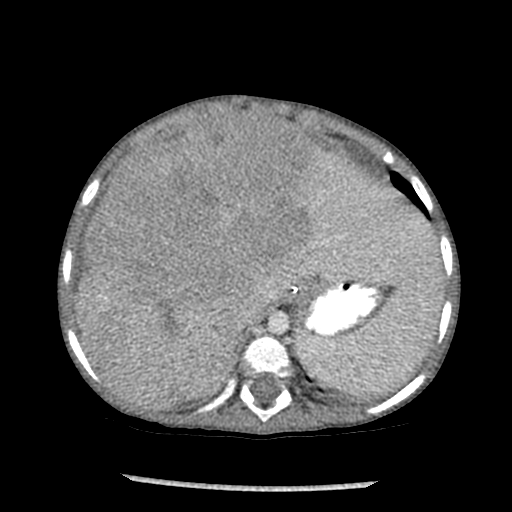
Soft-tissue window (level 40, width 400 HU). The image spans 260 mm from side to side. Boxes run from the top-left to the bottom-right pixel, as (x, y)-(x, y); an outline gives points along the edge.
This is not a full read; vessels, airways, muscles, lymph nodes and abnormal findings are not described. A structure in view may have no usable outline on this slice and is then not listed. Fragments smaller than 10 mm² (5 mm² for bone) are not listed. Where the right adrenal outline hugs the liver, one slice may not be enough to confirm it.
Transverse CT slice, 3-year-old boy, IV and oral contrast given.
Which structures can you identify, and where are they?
Liver at outline (234, 115) (274, 117) (317, 128) (355, 148) (387, 176) (402, 200) (427, 220) (435, 237) (444, 282) (437, 323) (433, 329) (429, 328) (424, 302) (417, 292) (410, 289) (393, 288) (369, 280) (294, 283) (242, 335) (231, 369) (215, 391) (196, 401) (181, 404) (157, 403) (134, 397) (114, 386) (99, 372) (80, 335) (75, 286) (88, 222) (116, 170) (139, 148) (180, 130). Spinal canal at outline (260, 372) (271, 373) (275, 375) (279, 380) (280, 392) (271, 401) (259, 401) (250, 392) (250, 381) (254, 375). Esophagus at outline (296, 285) (306, 285) (309, 288) (310, 294) (307, 301) (304, 304) (297, 307) (292, 307) (286, 303) (285, 294) (288, 288). Spleen: outline (402, 292) (411, 292) (417, 297) (429, 333) (424, 359) (404, 383) (376, 397) (351, 398) (322, 387) (310, 377) (295, 350) (294, 335) (298, 328) (319, 338) (343, 336) (361, 326). The stomach is at outline (344, 281) (384, 287) (387, 288) (387, 292) (369, 317) (343, 333) (325, 336) (304, 327) (304, 316) (312, 298) (327, 286). Left lung at outline (392, 171) (399, 174) (411, 185) (417, 197) (422, 202) (424, 209) (422, 210) (414, 204) (393, 185) (390, 180) (390, 173). The skeleton is at (63, 251)-(71, 281); outline (70, 331) (76, 337) (89, 367) (96, 377) (95, 379) (84, 367) (73, 350) (69, 340); (82, 180)-(98, 203); outline (231, 380) (233, 380) (233, 388) (231, 393) (219, 403) (212, 407) (208, 407) (224, 393); outline (244, 386) (247, 387) (253, 397) (252, 404) (264, 411) (272, 408) (276, 404) (276, 399) (284, 390) (288, 392) (291, 399) (287, 405) (271, 414) (264, 421) (242, 399) (241, 394) (242, 388); outline (264, 337) (274, 339) (284, 348) (283, 351) (287, 357) (285, 358) (287, 360) (287, 364) (281, 365) (276, 372) (265, 370) (257, 371) (252, 366) (252, 363) (245, 357) (246, 351) (249, 346) (254, 341); outline (420, 376) (423, 376) (421, 383) (403, 399) (377, 412) (369, 411) (370, 409) (375, 408) (393, 397); (384, 154)-(391, 161); (412, 177)-(431, 209); (439, 303)-(450, 340); (440, 238)-(451, 274). The outer skin contour is at outline (228, 94) (317, 106) (375, 132) (411, 162) (442, 211) (451, 230) (459, 262) (457, 321) (437, 373) (417, 396) (399, 409) (362, 425) (306, 432) (257, 435) (172, 428) (116, 410) (92, 390) (74, 365) (60, 328) (57, 273) (68, 222) (82, 188) (108, 150) (142, 122) (186, 102).